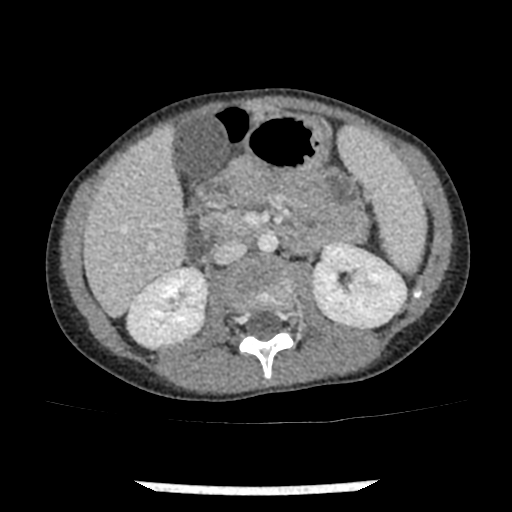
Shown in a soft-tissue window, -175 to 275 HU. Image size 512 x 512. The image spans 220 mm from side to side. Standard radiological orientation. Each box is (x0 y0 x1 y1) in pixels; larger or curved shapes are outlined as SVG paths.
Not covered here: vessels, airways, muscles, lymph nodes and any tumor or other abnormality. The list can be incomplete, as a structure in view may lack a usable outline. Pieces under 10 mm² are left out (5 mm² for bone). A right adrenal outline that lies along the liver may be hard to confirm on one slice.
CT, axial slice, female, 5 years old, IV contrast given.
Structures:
- Spinal canal: (248 310 281 341)
- Liver: outline M166 124H171L173 129L170 158L183 205L181 261L148 281L127 308L113 317L96 298L86 274L83 260L86 221L100 188L120 159L139 141Z; (242 103 279 110); 24.3 cm²
- Gallbladder: outline M197 113L209 114L223 125L229 148L224 165L215 173L201 179L181 173L176 168L172 156L177 124L182 119Z; 5.6 cm²
- Spleen: outline M345 124L364 128L382 140L405 165L419 192L425 212L426 243L421 263L413 274L404 273L396 267L382 248L374 204L338 150V131Z; 12.8 cm²
- Stomach: outline M282 113L307 116L323 130L327 149L322 163L317 168L302 171L274 169L246 151V140L255 125L267 116Z; 7.1 cm²
- Pancreas: outline M238 210L241 212V218L249 226V230L245 234L214 220L209 215L211 213Z; 1.0 cm²
- Duodenum: outline M190 206L198 209L206 218L232 230L242 238L240 240L221 242L216 247L212 257L205 263H189L185 258V250L187 241L186 210Z; outline M267 224H283L289 227L302 238L307 245L309 250L308 252L301 256L289 254L284 249L279 237L272 231H263L255 237L252 234L251 229L257 226Z; 5.0 cm²
- Small intestine: outline M240 156H247L271 170L284 173L310 172L324 166L341 168L363 194L362 210L369 224L367 241L331 240L319 250H313L286 221L293 213L292 204L286 195L278 191L268 193L269 207L264 211L239 208L208 211L193 204L191 186L214 176L229 161Z; 16.6 cm²
- Large intestine: (215 106 250 145); (365 203 378 240); 2.1 cm²
- Right kidney: outline M186 267L199 270L207 285L203 325L190 338L167 347L149 348L141 345L133 339L126 325L131 305L151 282Z; 9.2 cm²
- Left kidney: outline M334 242L374 254L403 280L405 300L397 313L384 324L372 328L344 325L327 317L317 306L312 290V274L322 259L324 246Z; 11.3 cm²
- Bones: outline M279 333L288 334L293 344L289 348L281 349L275 353L271 365V375L267 378L264 375L263 367L260 360L254 354L242 352L239 348V345L243 339L248 336H252L260 341H267Z
- Skin surface: outline M264 88L304 90L346 102L406 130L435 154L455 187L465 215L469 268L463 292L449 316L421 345L392 367L365 379L230 401L181 400L138 388L86 357L68 339L55 317L46 282V249L56 208L75 176L115 139L149 114L193 96Z